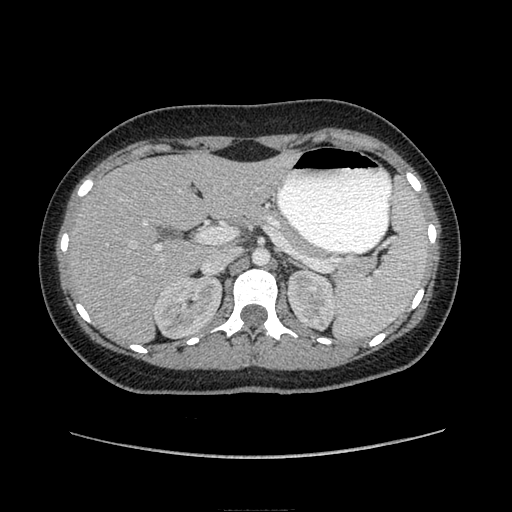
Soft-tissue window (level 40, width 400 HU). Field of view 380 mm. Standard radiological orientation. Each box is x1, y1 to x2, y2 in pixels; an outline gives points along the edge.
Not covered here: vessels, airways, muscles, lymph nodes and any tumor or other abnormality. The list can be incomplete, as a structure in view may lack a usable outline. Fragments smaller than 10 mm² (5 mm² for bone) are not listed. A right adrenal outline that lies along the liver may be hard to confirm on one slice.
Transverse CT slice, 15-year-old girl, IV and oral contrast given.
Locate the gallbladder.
Outline [163, 224, 169, 224, 175, 227, 179, 231, 179, 238, 173, 241, 163, 240, 160, 238, 157, 230]; area 1.8 cm².
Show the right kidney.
Outline [202, 276, 214, 277, 221, 285, 221, 298, 217, 309, 210, 319, 193, 333, 178, 338, 165, 336, 160, 331, 155, 318, 155, 305, 160, 293, 175, 280, 183, 277, 197, 279]; area 17.7 cm².
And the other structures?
- Liver: outline [289, 150, 298, 152, 262, 206, 234, 217, 207, 216, 184, 231, 167, 222, 156, 226, 154, 232, 160, 241, 177, 243, 186, 240, 205, 255, 194, 273, 170, 279, 156, 293, 151, 307, 155, 333, 150, 341, 128, 341, 114, 335, 96, 320, 77, 291, 70, 254, 82, 207, 104, 177, 126, 164, 153, 157, 208, 153, 247, 163, 267, 160]; area 120.2 cm²
- Vertebral canal: outline [248, 305, 257, 305, 265, 309, 266, 318, 261, 324, 255, 326, 249, 325, 241, 318, 241, 311, 244, 307]
- Pancreas: outline [271, 211, 277, 214, 305, 242, 312, 247, 327, 253, 328, 255, 325, 258, 319, 258, 310, 255, 305, 255, 299, 252, 285, 236, 280, 223, 269, 215]; area 3.6 cm²
- Stomach: outline [319, 146, 359, 150, 390, 175, 387, 228, 380, 241, 366, 252, 341, 254, 319, 248, 304, 237, 276, 206, 276, 192, 295, 160, 303, 151]; area 54.4 cm²
- Left kidney: outline [298, 270, 312, 272, 324, 278, 331, 285, 334, 298, 334, 311, 331, 321, 322, 331, 302, 322, 296, 316, 290, 305, 288, 299, 289, 278, 291, 274]; area 12.1 cm²
- Spleen: outline [398, 174, 414, 194, 423, 214, 427, 236, 423, 273, 405, 306, 389, 323, 365, 339, 340, 340, 333, 333, 337, 312, 334, 289, 373, 273, 398, 238, 398, 233, 391, 226, 394, 179]; area 39.7 cm²
- Bone: x1=60 y1=234 x2=68 y2=251; x1=76 y1=304 x2=90 y2=321; x1=78 y1=180 x2=92 y2=195; x1=130 y1=344 x2=146 y2=353; x1=187 y1=337 x2=198 y2=344; outline [252, 269, 264, 270, 273, 276, 277, 288, 274, 302, 275, 314, 280, 323, 293, 332, 296, 337, 289, 333, 282, 333, 278, 339, 271, 336, 264, 325, 267, 319, 267, 310, 258, 303, 246, 304, 241, 309, 240, 319, 243, 323, 237, 331, 228, 335, 224, 330, 217, 329, 228, 320, 234, 310, 234, 284, 236, 280, 240, 275]; x1=318 y1=337 x2=330 y2=344; x1=369 y1=333 x2=384 y2=345; x1=406 y1=173 x2=420 y2=190; x1=411 y1=289 x2=423 y2=308; x1=427 y1=224 x2=436 y2=242
- Body surface (skin): outline [312, 98, 355, 104, 390, 122, 428, 160, 449, 195, 459, 230, 459, 274, 447, 317, 426, 352, 413, 364, 395, 373, 310, 393, 137, 393, 109, 382, 91, 369, 54, 325, 42, 294, 38, 268, 40, 234, 48, 205, 74, 163, 114, 127, 151, 110, 192, 104, 269, 104]